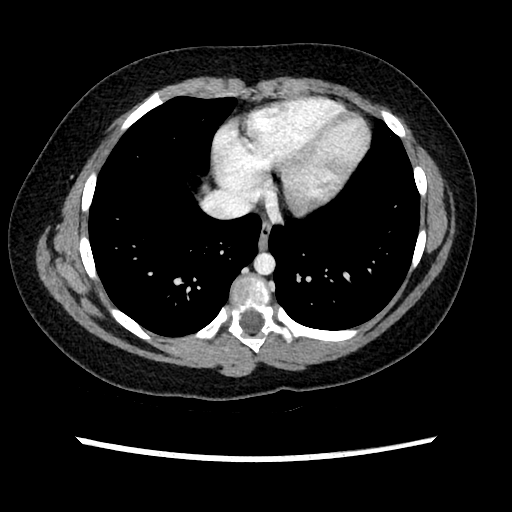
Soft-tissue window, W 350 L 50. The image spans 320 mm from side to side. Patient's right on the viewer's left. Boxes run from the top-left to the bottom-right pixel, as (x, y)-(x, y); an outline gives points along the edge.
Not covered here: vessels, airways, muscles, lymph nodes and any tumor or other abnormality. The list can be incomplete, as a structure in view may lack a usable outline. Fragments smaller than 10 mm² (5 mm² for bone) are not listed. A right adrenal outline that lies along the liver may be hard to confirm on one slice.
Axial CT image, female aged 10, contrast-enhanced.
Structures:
| Label | Position |
|---|---|
| Right lung | outline (179, 96) (235, 100) (233, 108) (211, 138) (206, 169) (198, 170) (200, 162) (191, 163) (180, 170) (181, 181) (195, 205) (206, 216) (225, 221) (254, 214) (261, 221) (261, 226) (257, 252) (229, 284) (227, 298) (217, 314) (192, 333) (162, 335) (139, 323) (110, 298) (96, 268) (88, 223) (98, 177) (114, 147) (144, 115) with a hole (178, 275) (185, 284) (175, 286) (171, 282) with a hole (186, 285) (192, 286) (189, 301) (183, 291) |
| Heart | outline (304, 96) (338, 100) (369, 124) (368, 148) (338, 191) (324, 204) (297, 217) (262, 207) (221, 189) (214, 180) (210, 163) (212, 141) (219, 127) (257, 106) |
| Vertebral canal | (240, 310)-(264, 334) |
| Esophagus | (259, 220)-(270, 251) |
| Left lung | outline (379, 120) (401, 141) (419, 195) (419, 223) (409, 266) (391, 298) (367, 320) (344, 329) (303, 325) (293, 319) (276, 298) (276, 259) (268, 246) (270, 233) (275, 226) (285, 226) (295, 220) (307, 222) (324, 213) (344, 191) (366, 157) with a hole (344, 269) (350, 275) (351, 283) (342, 276) |
| Bone | (80, 239)-(95, 276); (82, 176)-(95, 209); outline (115, 310) (121, 312) (133, 320) (147, 335) (147, 337) (140, 337) (123, 326) (115, 318) (113, 314); outline (155, 94) (158, 96) (160, 102) (129, 125) (124, 126) (124, 123) (127, 118); outline (222, 310) (225, 311) (226, 318) (219, 325) (214, 334) (210, 337) (198, 336) (198, 333) (207, 326); outline (249, 300) (255, 304) (263, 304) (269, 307) (273, 312) (271, 317) (272, 321) (282, 329) (285, 328) (286, 325) (278, 317) (278, 311) (281, 309) (292, 320) (302, 326) (317, 330) (351, 330) (353, 334) (340, 341) (326, 341) (305, 335) (292, 334) (287, 337) (277, 331) (269, 331) (265, 333) (262, 330) (265, 323) (263, 314) (254, 306) (250, 305) (239, 312) (238, 323) (241, 328) (241, 336) (243, 338) (261, 339) (263, 341) (255, 351) (235, 336) (230, 330) (233, 319) (232, 312) (239, 310); (256, 282)-(267, 301); outline (385, 112) (393, 116) (401, 124) (404, 130) (404, 133) (402, 135) (397, 134) (388, 126) (383, 116); (413, 232)-(425, 263); (414, 168)-(426, 193) |
| Body surface (skin) | outline (296, 42) (355, 48) (389, 63) (427, 96) (457, 136) (473, 174) (477, 210) (467, 266) (451, 306) (433, 332) (409, 354) (380, 371) (342, 385) (206, 401) (145, 395) (106, 383) (73, 361) (46, 335) (28, 311) (16, 287) (8, 253) (8, 226) (16, 196) (26, 176) (72, 107) (101, 80) (136, 60) (193, 46) |